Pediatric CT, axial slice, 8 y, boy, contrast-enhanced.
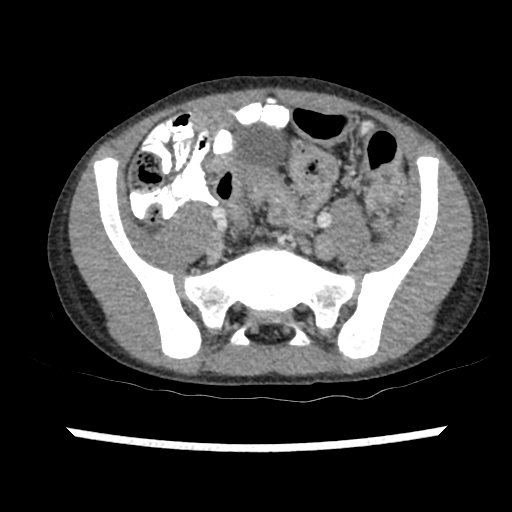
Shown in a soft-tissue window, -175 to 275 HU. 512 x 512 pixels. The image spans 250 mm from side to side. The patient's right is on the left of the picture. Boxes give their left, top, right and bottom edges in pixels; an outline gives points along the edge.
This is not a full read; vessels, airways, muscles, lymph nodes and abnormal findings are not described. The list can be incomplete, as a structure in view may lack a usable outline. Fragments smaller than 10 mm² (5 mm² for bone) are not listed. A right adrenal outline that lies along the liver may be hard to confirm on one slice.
On this slice:
Large bowel: left=128, top=151, right=163, bottom=193; left=144, top=203, right=162, bottom=226; outline (293, 106) (326, 112) (350, 112) (359, 116) (347, 140) (329, 150) (338, 163) (333, 190) (313, 216) (313, 228) (307, 233) (298, 234) (289, 227) (269, 224) (270, 205) (265, 199) (259, 208) (253, 200) (245, 200) (250, 224) (244, 231) (237, 231) (225, 206) (210, 192) (210, 181) (220, 170) (243, 165) (274, 170) (290, 187) (292, 180) (286, 172) (286, 163) (290, 143) (297, 136) (289, 117); outline (380, 127) (389, 130) (395, 136) (401, 149) (406, 174) (403, 209) (393, 228) (385, 236) (376, 235) (367, 225) (365, 202) (369, 182) (363, 171) (364, 138) (372, 130)
Small bowel: outline (267, 97) (277, 98) (286, 104) (288, 123) (278, 128) (255, 121) (239, 127) (235, 136) (237, 161) (216, 169) (207, 182) (207, 191) (217, 202) (216, 206) (193, 200) (165, 219) (162, 205) (154, 201) (146, 206) (141, 218) (133, 214) (130, 194) (154, 192) (165, 180) (162, 157) (139, 148) (153, 127) (181, 112) (238, 109); left=360, top=118, right=376, bottom=136
Bladder: left=237, top=123, right=286, bottom=166
Bone: outline (107, 157) (118, 163) (118, 211) (131, 247) (146, 263) (173, 276) (181, 307) (199, 331) (199, 348) (187, 358) (174, 358) (163, 352) (157, 320) (148, 297) (104, 228) (94, 163); outline (261, 249) (285, 250) (329, 272) (354, 279) (352, 295) (339, 307) (331, 327) (318, 326) (314, 311) (303, 302) (280, 311) (253, 309) (237, 300) (226, 309) (220, 327) (209, 327) (204, 322) (200, 309) (185, 293) (185, 279) (213, 271); left=231, top=328, right=248, bottom=345; left=290, top=328, right=309, bottom=345; outline (421, 156) (438, 160) (438, 211) (434, 230) (392, 296) (376, 351) (367, 357) (351, 358) (339, 349) (338, 336) (356, 310) (364, 275) (393, 265) (408, 248) (416, 232) (421, 201) (416, 162)
Body surface (skin): outline (245, 75) (309, 77) (367, 94) (424, 126) (464, 166) (479, 191) (487, 215) (489, 273) (475, 315) (464, 331) (440, 353) (406, 371) (366, 381) (303, 386) (212, 387) (167, 381) (130, 369) (103, 353) (71, 322) (58, 299) (50, 274) (47, 240) (56, 201) (75, 164) (103, 134) (162, 97) (197, 82)